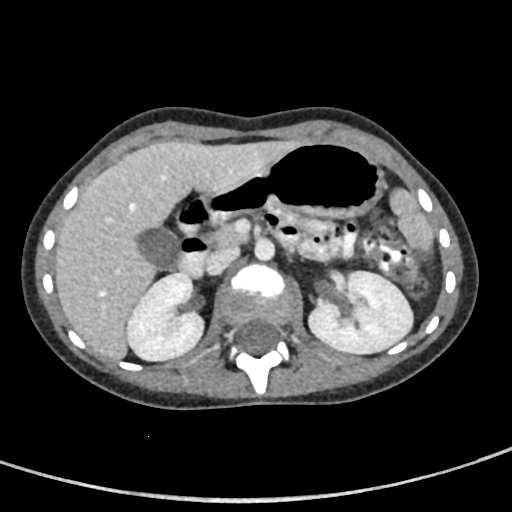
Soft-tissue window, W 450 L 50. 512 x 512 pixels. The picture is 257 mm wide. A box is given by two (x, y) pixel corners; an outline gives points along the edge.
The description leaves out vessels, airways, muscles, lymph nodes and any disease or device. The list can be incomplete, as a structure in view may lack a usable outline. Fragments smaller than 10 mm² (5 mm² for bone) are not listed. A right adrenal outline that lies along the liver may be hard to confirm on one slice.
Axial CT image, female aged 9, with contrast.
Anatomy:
The liver is at outline (292, 140) (300, 142) (258, 171) (217, 191) (203, 193) (194, 190) (176, 203) (163, 223) (141, 229) (133, 239) (135, 249) (156, 273) (127, 321) (125, 354) (119, 359) (112, 359) (98, 353) (84, 341) (60, 301) (56, 248) (68, 214) (100, 173) (141, 148) (163, 142) (238, 145). Right kidney: outline (176, 273) (186, 275) (192, 286) (190, 296) (177, 308) (177, 313) (197, 313) (203, 320) (203, 331) (197, 343) (181, 355) (164, 360) (143, 359) (135, 353) (128, 341) (130, 318) (142, 295) (155, 282). Gallbladder: outline (150, 227) (166, 228) (177, 238) (180, 248) (179, 258) (177, 264) (173, 268) (166, 269) (152, 265) (147, 262) (138, 251) (135, 244) (135, 238) (142, 230). Duodenum: outline (200, 195) (203, 197) (205, 205) (211, 214) (221, 219) (224, 224) (216, 234) (215, 244) (207, 255) (203, 275) (198, 279) (193, 279) (178, 269) (183, 234) (175, 218) (181, 204). Stomach at outline (320, 141) (354, 146) (381, 169) (381, 193) (363, 213) (334, 217) (273, 204) (225, 221) (207, 206) (205, 194) (238, 184) (296, 146). The pancreas is at outline (232, 222) (234, 223) (234, 229) (239, 234) (249, 234) (248, 240) (240, 244) (228, 246) (219, 245) (216, 241) (219, 232) (226, 224). Vertebral canal at outline (255, 316) (260, 316) (271, 320) (275, 323) (278, 330) (278, 337) (275, 344) (271, 348) (260, 354) (254, 354) (243, 350) (238, 345) (234, 337) (234, 332) (237, 326) (249, 318). Small bowel at outline (272, 206) (329, 218) (356, 220) (359, 233) (352, 256) (346, 260) (320, 261) (309, 259) (286, 248) (270, 234) (256, 214) (257, 211). The left kidney is at outline (353, 270) (371, 272) (388, 280) (403, 295) (411, 309) (412, 324) (409, 331) (382, 350) (363, 354) (347, 353) (320, 340) (310, 328) (309, 316) (317, 306) (335, 306) (345, 319) (362, 301) (363, 298) (347, 286) (347, 276). Large bowel at outline (378, 206) (389, 213) (390, 225) (420, 260) (419, 272) (428, 284) (428, 293) (422, 300) (410, 297) (399, 284) (380, 273) (373, 264) (359, 259) (354, 254) (362, 230) (373, 209). Spleen: outline (397, 186) (406, 189) (411, 194) (433, 230) (437, 270) (439, 274) (439, 280) (436, 283) (431, 280) (422, 260) (398, 229) (397, 217) (390, 208) (388, 201) (390, 191). The bone is at (43, 230)-(54, 249); (43, 274)-(52, 292); (63, 187)-(77, 209); (68, 331)-(84, 348); (119, 362)-(141, 370); outline (263, 265) (274, 270) (281, 277) (284, 285) (280, 293) (274, 297) (264, 297) (259, 291) (256, 291) (252, 294) (247, 289) (234, 289) (232, 287) (231, 281) (240, 270) (248, 266); outline (280, 342) (283, 342) (287, 349) (287, 359) (283, 356) (276, 365) (272, 366) (268, 370) (265, 390) (263, 393) (258, 393) (255, 390) (248, 374) (243, 369) (238, 367) (236, 363) (236, 358) (243, 352) (253, 358) (259, 359) (272, 350) (276, 351) (277, 346); (389, 342)-(406, 354); (418, 189)-(432, 211); (426, 316)-(438, 333); (439, 229)-(449, 247); (445, 271)-(455, 292). Body surface (skin): outline (161, 107) (193, 107) (246, 116) (305, 107) (331, 107) (357, 113) (388, 131) (444, 186) (469, 231) (477, 259) (477, 293) (471, 314) (458, 336) (435, 360) (408, 379) (374, 395) (344, 403) (165, 409) (123, 399) (77, 374) (49, 347) (28, 313) (21, 272) (28, 228) (49, 190) (98, 140) (125, 120).